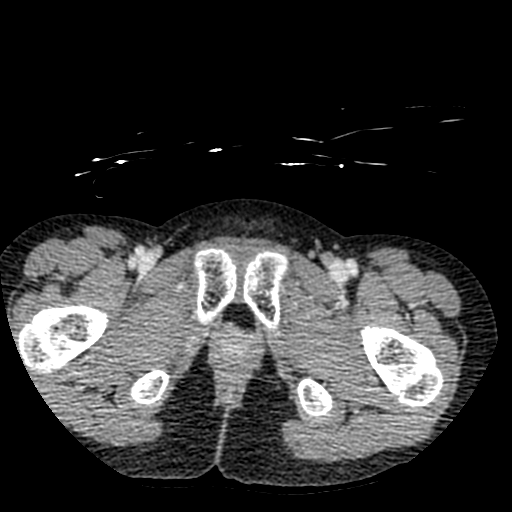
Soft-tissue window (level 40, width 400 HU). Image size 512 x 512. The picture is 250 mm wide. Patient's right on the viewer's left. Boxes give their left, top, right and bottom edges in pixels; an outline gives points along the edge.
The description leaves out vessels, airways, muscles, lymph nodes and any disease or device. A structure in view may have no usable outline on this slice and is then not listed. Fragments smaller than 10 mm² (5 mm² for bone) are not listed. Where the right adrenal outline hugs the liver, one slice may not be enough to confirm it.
Transverse CT slice, female aged 7, with intravenous and oral contrast.
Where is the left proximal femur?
Outline (379, 327) (386, 327) (401, 334) (422, 345) (433, 355) (433, 366) (440, 372) (442, 380) (439, 389) (426, 405) (410, 405) (398, 400) (370, 363) (364, 347) (363, 332) (367, 328).
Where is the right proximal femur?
Outline (72, 306) (88, 306) (104, 313) (106, 321) (101, 334) (81, 352) (51, 371) (40, 371) (30, 367) (24, 360) (20, 348) (22, 330) (42, 310).
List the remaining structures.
- Other bones: left=131, top=370, right=168, bottom=404; left=196, top=249, right=235, bottom=320; left=244, top=252, right=286, bottom=328; left=298, top=379, right=331, bottom=415
- Skin surface: outline (235, 198) (284, 204) (347, 234) (394, 234) (429, 242) (460, 260) (479, 281) (495, 320) (493, 348) (479, 379) (459, 410) (440, 433) (411, 458) (365, 479) (319, 487) (246, 484) (214, 473) (183, 480) (145, 479) (127, 475) (102, 460) (70, 432) (48, 405) (24, 364) (1, 301) (1, 248) (27, 228) (54, 216) (104, 214) (160, 222) (196, 206)